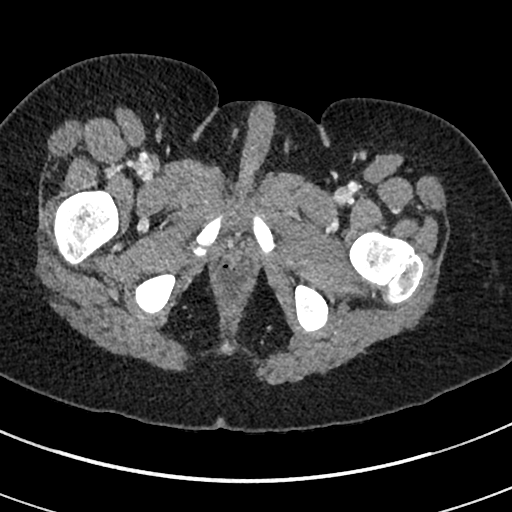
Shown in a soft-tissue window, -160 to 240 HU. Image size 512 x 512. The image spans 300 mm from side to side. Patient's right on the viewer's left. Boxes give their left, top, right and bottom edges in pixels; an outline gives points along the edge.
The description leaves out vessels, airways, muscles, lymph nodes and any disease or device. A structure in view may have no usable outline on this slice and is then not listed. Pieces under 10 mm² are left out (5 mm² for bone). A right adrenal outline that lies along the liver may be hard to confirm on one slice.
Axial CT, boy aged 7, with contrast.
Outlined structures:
[{"structure": "rectum", "location": ["outline (221, 262) (249, 266) (252, 270) (246, 295) (238, 312) (232, 318) (227, 317) (224, 313) (213, 275) (215, 267)"]},
{"structure": "upper right femur", "location": ["outline (98, 190) (105, 191) (112, 199) (117, 210) (118, 229) (81, 261) (71, 263) (63, 256) (56, 240) (54, 232) (56, 211) (66, 199) (74, 194)"]},
{"structure": "upper left femur", "location": ["outline (367, 232) (377, 232) (388, 238) (403, 240) (414, 249) (420, 258) (423, 264) (421, 278) (406, 299) (395, 303) (389, 302) (386, 298) (388, 285) (386, 283) (379, 284) (363, 277) (352, 265) (349, 256) (350, 248) (358, 237)"]},
{"structure": "remaining bones", "location": ["outline (165, 274) (170, 274) (174, 278) (174, 284) (171, 289) (169, 297) (165, 304) (159, 310) (152, 313) (147, 312) (136, 301) (136, 289) (145, 281)", "left=194, top=247, right=205, bottom=255", "outline (217, 218) (219, 218) (220, 221) (218, 232) (214, 240) (206, 245) (199, 243) (197, 241) (197, 237) (202, 230) (210, 222)", "outline (257, 216) (268, 227) (272, 236) (273, 247) (267, 252) (265, 252) (262, 249) (254, 233) (254, 218)", "outline (299, 285) (310, 288) (318, 293) (327, 306) (327, 319) (325, 323) (321, 327) (312, 331) (307, 331) (300, 324) (297, 318) (295, 290)"]},
{"structure": "body surface (skin)", "location": ["outline (115, 53) (151, 54) (190, 64) (202, 71) (219, 94) (230, 101) (274, 102) (316, 115) (345, 98) (377, 98) (421, 108) (452, 124) (477, 148) (510, 192) (510, 365) (420, 407) (381, 419) (330, 429) (264, 435) (153, 427) (119, 415) (75, 409) (2, 381) (1, 118) (56, 72) (81, 60)"]}]